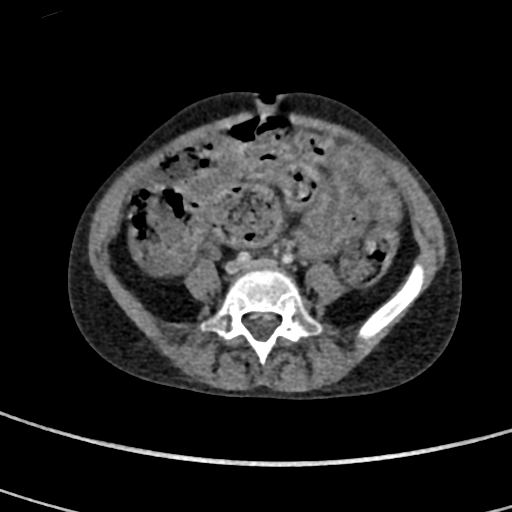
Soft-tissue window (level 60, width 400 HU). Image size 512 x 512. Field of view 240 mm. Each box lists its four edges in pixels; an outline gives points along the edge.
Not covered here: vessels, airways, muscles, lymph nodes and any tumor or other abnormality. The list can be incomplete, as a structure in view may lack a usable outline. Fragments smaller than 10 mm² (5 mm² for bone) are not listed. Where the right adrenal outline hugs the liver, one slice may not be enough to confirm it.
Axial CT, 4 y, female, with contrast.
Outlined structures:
- Small bowel: outline (349, 143) (361, 148) (395, 188) (403, 220) (397, 227) (372, 225) (332, 258) (313, 261) (302, 256) (296, 248) (296, 226) (302, 213) (319, 199) (332, 156); area 16.4 cm²
- Large bowel: outline (260, 112) (319, 130) (333, 139) (334, 147) (316, 199) (301, 209) (280, 236) (265, 247) (229, 247) (209, 231) (193, 265) (184, 274) (153, 277) (142, 272) (134, 263) (127, 242) (126, 200) (133, 187) (168, 154) (226, 124); outline (373, 227) (384, 227) (394, 230) (398, 236) (397, 247) (387, 269) (379, 280) (365, 289) (356, 289) (343, 278) (340, 271) (340, 258) (348, 247) (358, 242); area 54.1 cm²
- Bone: outline (265, 271) (277, 272) (290, 281) (297, 291) (305, 313) (321, 325) (321, 330) (309, 337) (301, 335) (295, 341) (277, 336) (262, 363) (243, 334) (227, 339) (217, 331) (202, 331) (200, 324) (210, 320) (222, 309) (228, 294) (239, 279) (252, 272) with a hole (251, 310) (274, 311) (282, 316) (282, 323) (265, 342) (256, 341) (240, 321) (241, 315); outline (417, 265) (422, 270) (422, 282) (417, 294) (386, 325) (373, 335) (368, 337) (364, 337) (361, 335) (360, 330) (362, 327) (377, 311) (390, 301) (403, 288)
- Body surface (skin): outline (234, 91) (265, 96) (309, 92) (347, 104) (391, 138) (439, 198) (450, 220) (459, 251) (460, 308) (455, 328) (443, 351) (412, 379) (383, 393) (325, 401) (213, 395) (131, 375) (97, 353) (81, 333) (69, 301) (68, 262) (78, 221) (90, 198) (118, 164) (172, 115) (200, 99)